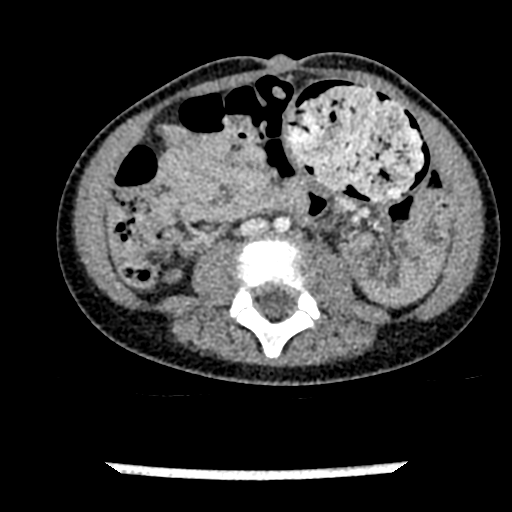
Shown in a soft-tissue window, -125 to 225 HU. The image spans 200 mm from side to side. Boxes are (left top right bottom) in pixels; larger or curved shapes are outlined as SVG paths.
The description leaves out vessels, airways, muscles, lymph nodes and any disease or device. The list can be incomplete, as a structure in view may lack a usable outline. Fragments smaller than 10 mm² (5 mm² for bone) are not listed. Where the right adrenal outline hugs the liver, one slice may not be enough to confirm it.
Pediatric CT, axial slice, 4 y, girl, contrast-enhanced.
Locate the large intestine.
Outline M134 144H145L154 150L158 163L155 194L161 217L180 232V240L173 249L148 255L149 261L163 272L172 267L180 269V280L176 283L160 281L149 291L136 289L121 276L113 261L107 235L110 181L118 162Z; outline M264 73L295 82L325 76L350 78L375 86L400 100L417 118L429 148L430 167L421 185L409 195L390 202L370 204L353 201L310 181L288 155L281 137L255 141L190 132L179 124L175 111L180 101L225 90Z.
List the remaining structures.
- Small intestine: outline M158 124H174L183 130L172 142L173 151L181 158L197 154L204 144V136L255 143L278 138L295 169L328 195L331 205L320 218L305 227L281 209H269L226 222L170 223L164 218L159 202L164 189L157 181L160 161L167 146L165 140L154 132Z; outline M434 166L443 178L452 205L451 235L443 267L433 285L419 299L400 307L378 303L355 280L337 245L364 231L381 240L384 224L378 209L415 194Z
- Urinary bladder: (174 133 201 156)
- Bones: outline M264 240L285 242L295 249L292 266L301 280V287L298 289L280 280H268L249 286L246 289L255 310L268 322L280 323L295 313L300 295L304 291L314 300L318 311V316L312 324L291 336L274 357L268 356L259 338L231 314L236 295L246 286L240 275V256L247 245Z
- Skin surface: outline M321 53L362 56L399 74L452 120L481 160L497 205L500 246L493 281L471 321L445 346L411 365L360 379L299 387L251 385L202 377L142 357L103 334L70 293L60 266L56 241L62 193L70 172L87 145L129 106L204 64L229 57Z